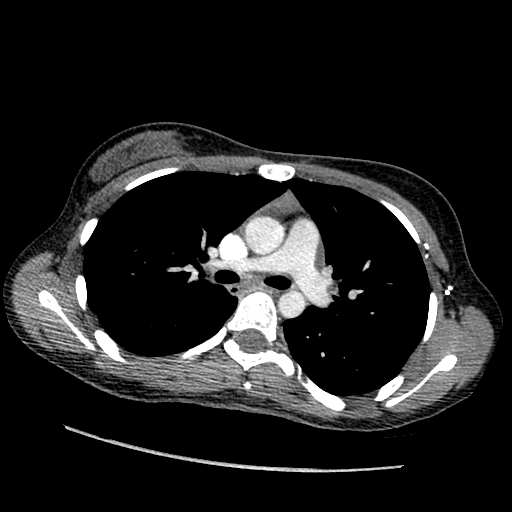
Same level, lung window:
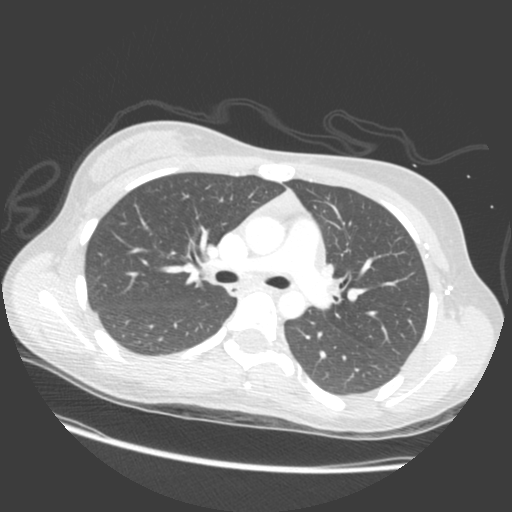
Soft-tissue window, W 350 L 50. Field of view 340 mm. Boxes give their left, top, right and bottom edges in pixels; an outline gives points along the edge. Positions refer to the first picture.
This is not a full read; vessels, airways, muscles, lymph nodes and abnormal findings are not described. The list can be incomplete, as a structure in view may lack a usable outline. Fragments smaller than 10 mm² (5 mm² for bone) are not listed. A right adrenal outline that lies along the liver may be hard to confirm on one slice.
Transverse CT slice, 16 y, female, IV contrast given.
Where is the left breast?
Outline (366, 161) (381, 162) (403, 168) (420, 176) (436, 188) (455, 213) (463, 239) (464, 255) (458, 258) (447, 256) (428, 220) (406, 197) (395, 189) (355, 171) (354, 167) (358, 163).
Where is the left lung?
Outline (295, 178) (348, 188) (380, 204) (405, 229) (421, 257) (429, 285) (423, 332) (399, 370) (388, 381) (368, 391) (341, 395) (323, 389) (304, 370) (286, 340) (284, 323) (287, 320) (298, 318) (312, 306) (325, 310) (337, 304) (345, 288) (341, 288) (344, 279) (334, 276) (334, 266) (326, 261) (326, 248) (316, 220) (291, 188) (291, 181) with a hole (369, 257) (372, 262) (361, 274) (361, 267) with a hole (350, 287) (364, 287) (366, 290) (351, 302) (347, 298).
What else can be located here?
- Right breast: outline (160, 122) (203, 128) (228, 138) (233, 146) (224, 154) (172, 155) (145, 161) (124, 170) (85, 197) (73, 194) (71, 188) (81, 167) (105, 141) (124, 130)
- Right lung: outline (186, 171) (233, 176) (255, 174) (282, 183) (284, 191) (255, 210) (216, 245) (201, 244) (204, 258) (199, 265) (210, 279) (220, 270) (228, 270) (237, 276) (236, 281) (224, 285) (237, 303) (221, 327) (207, 339) (182, 351) (167, 355) (140, 355) (115, 341) (90, 308) (83, 267) (85, 247) (100, 218) (123, 195) (155, 178) with a hole (188, 263) (199, 271) (195, 280) (180, 269)
- Esophagus: left=227, top=282, right=248, bottom=295
- Spinal canal: left=238, top=329, right=265, bottom=352
- Thymus: outline (289, 189) (295, 199) (305, 211) (276, 210) (271, 208) (260, 209)
- Skeleton: outline (43, 290) (47, 291) (54, 297) (66, 318) (91, 343) (93, 349) (90, 349) (81, 341) (72, 329) (56, 312) (43, 306) (40, 303) (38, 295); left=75, top=276, right=86, bottom=308; left=80, top=219, right=96, bottom=243; outline (97, 330) (102, 331) (111, 339) (117, 347) (118, 354) (124, 360) (123, 361) (115, 360) (102, 349) (94, 335); outline (167, 168) (176, 169) (169, 173) (148, 179) (129, 189) (126, 188) (128, 184) (141, 176) (157, 170); outline (223, 328) (225, 328) (225, 334) (219, 343) (208, 350) (196, 353) (188, 357) (183, 357) (183, 355) (187, 351) (209, 340); outline (230, 339) (233, 340) (238, 345) (239, 350) (244, 353) (254, 354) (271, 350) (278, 354) (284, 354) (291, 361) (293, 365) (293, 372) (287, 375) (278, 364) (272, 361) (262, 362) (253, 365) (246, 370) (244, 369) (243, 366) (237, 362) (224, 348) (224, 344); left=227, top=292, right=276, bottom=341; left=244, top=383, right=250, bottom=388; left=259, top=164, right=293, bottom=180; left=298, top=367, right=300, bottom=372; outline (308, 380) (323, 391) (339, 398) (343, 402) (344, 406) (340, 410) (334, 410) (318, 401) (304, 385) (308, 382); outline (398, 376) (401, 376) (403, 379) (398, 388) (384, 399) (377, 400) (376, 397) (380, 389); outline (383, 201) (396, 207) (408, 219) (418, 235) (418, 242) (414, 239) (400, 220) (383, 203); outline (447, 355) (454, 355) (456, 357) (456, 362) (453, 367) (446, 371) (440, 370) (433, 373) (415, 391) (413, 391) (409, 395) (391, 406) (386, 405) (386, 402) (388, 400) (399, 397) (418, 385); outline (432, 293) (435, 295) (437, 300) (436, 318) (432, 332) (429, 337) (426, 340) (424, 340) (428, 319) (430, 295)
- Outer skin contour: outline (153, 122) (199, 126) (264, 150) (383, 162) (413, 172) (433, 185) (453, 209) (471, 266) (495, 299) (501, 314) (495, 344) (470, 393) (443, 412) (399, 429) (349, 433) (317, 429) (271, 415) (233, 409) (121, 399) (83, 383) (31, 350) (10, 324) (1, 295) (2, 281) (18, 255) (56, 219) (78, 170) (91, 153) (115, 134)